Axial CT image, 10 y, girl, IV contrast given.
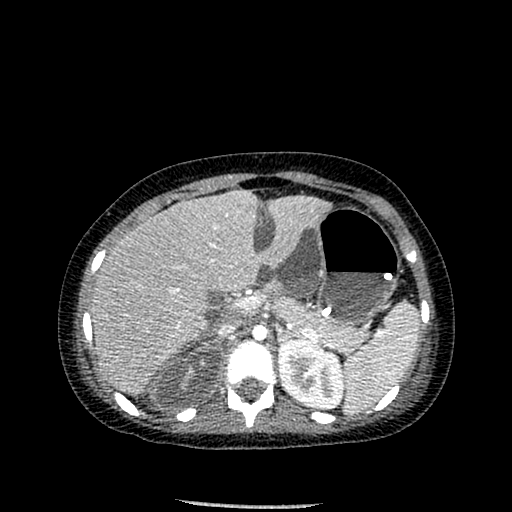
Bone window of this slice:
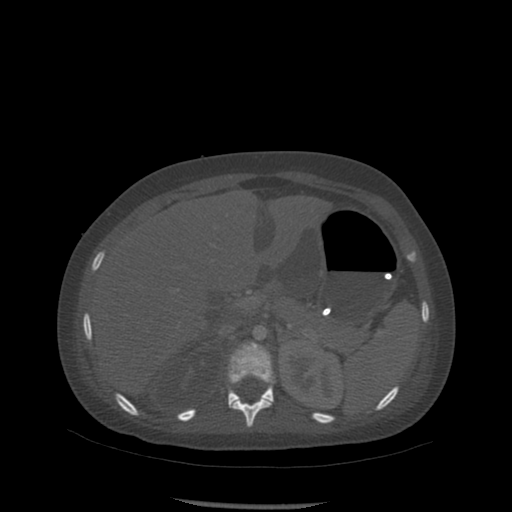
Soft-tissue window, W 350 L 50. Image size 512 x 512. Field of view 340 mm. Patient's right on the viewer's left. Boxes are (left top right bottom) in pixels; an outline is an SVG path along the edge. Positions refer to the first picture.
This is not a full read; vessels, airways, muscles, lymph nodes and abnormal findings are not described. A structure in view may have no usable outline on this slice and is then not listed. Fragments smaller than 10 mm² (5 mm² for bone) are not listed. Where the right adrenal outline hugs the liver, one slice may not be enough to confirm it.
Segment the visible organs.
Liver: outline M236 190H247L264 201L312 196L326 201L331 207L313 227L301 234L276 269L261 265L254 281L237 291L229 293L217 288L207 289L203 300L206 330L180 346L156 370L141 393L129 394L119 390L105 378L100 368L92 319L94 288L106 259L131 231L167 208L183 201Z; (263 279 284 294)
Right kidney: outline M196 342H210L222 352L223 370L215 391L203 401L182 409L172 411L158 409L150 399L148 389L151 382L174 355Z
Gallbladder: (206 289 224 309)
Spinal canal: (237 378 263 400)
Pancreas: outline M278 296H285L295 300L332 324L363 330L367 332L368 336L356 348L348 352L340 351L320 341L307 331L290 323L279 315L271 305V299Z
Left adrenal gland: outline M275 322H278L283 328L300 334L306 338L291 336L281 342H277Z
Left kidney: outline M290 339L309 340L336 356L343 384L342 398L337 406L332 408L311 407L298 401L285 389L279 374L278 353L281 345Z
Stomach: outline M337 208H354L373 218L390 238L399 258L392 294L375 314L356 323L331 321L320 313L317 305L325 274L319 223L326 213Z
Spleen: outline M398 302L411 303L419 314V336L411 361L397 382L380 398L362 410L346 415L342 410L345 394L344 361L377 334L390 310Z
Bones: (82 313 92 339); (92 251 104 270); outline M118 393L121 394L135 407L138 412L137 415H132L122 409L115 398V395Z; (177 408 195 421); outline M247 342L262 346L269 353L274 380L271 385L273 392L271 405L261 409L249 427L246 425L242 412L229 407L227 402L228 391L232 390L239 396L242 402L251 405L259 399L269 385L263 380L251 375H246L235 383L229 380L228 365L230 363V356L240 344Z; (312 412 334 423); outline M394 386L398 387V391L395 397L381 409H375L378 402Z; (407 251 415 261); (421 301 429 321)
Skin surface: outline M239 152H317L361 162L395 183L427 227L447 269L453 297L455 337L445 382L430 407L411 425L386 437L357 443L285 449H195L154 443L116 431L89 413L75 395L60 358L58 304L66 268L84 233L122 193L149 174L188 160Z